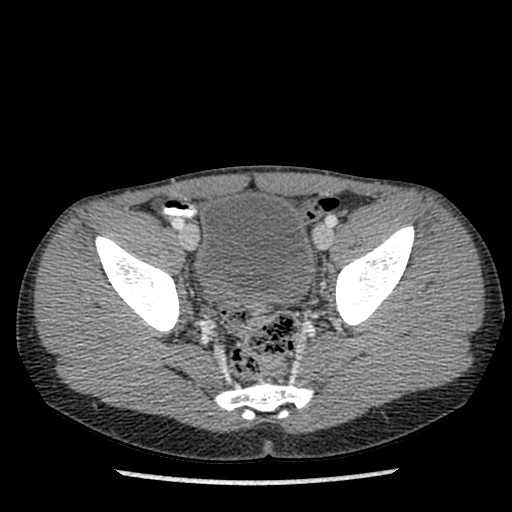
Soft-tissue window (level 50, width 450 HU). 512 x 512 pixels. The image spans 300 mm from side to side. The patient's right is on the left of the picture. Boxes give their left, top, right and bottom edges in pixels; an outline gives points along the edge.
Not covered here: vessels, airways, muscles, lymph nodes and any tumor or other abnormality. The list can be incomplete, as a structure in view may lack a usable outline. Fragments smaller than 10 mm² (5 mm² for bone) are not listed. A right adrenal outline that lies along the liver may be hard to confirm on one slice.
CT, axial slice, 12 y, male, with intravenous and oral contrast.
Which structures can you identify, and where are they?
Small intestine: left=155, top=198, right=197, bottom=216. Large intestine at left=216, top=302, right=275, bottom=336; left=300, top=196, right=340, bottom=225. Urinary bladder at outline (252, 192) (286, 200) (307, 236) (313, 258) (311, 282) (304, 296) (293, 303) (213, 298) (203, 292) (196, 277) (194, 263) (203, 238) (200, 209) (218, 198). Rectum at outline (281, 311) (290, 312) (297, 319) (299, 326) (296, 346) (283, 379) (262, 382) (244, 380) (235, 376) (228, 366) (230, 352) (258, 322). The bones are at outline (98, 237) (111, 240) (135, 258) (162, 270) (172, 279) (177, 293) (179, 312) (176, 322) (170, 329) (161, 331) (149, 325) (114, 289) (96, 247); left=216, top=384, right=311, bottom=411; left=243, top=410, right=253, bottom=419; outline (407, 226) (413, 230) (413, 240) (399, 280) (368, 317) (354, 325) (347, 323) (340, 315) (336, 303) (338, 275) (345, 266) (372, 251); left=493, top=256, right=508, bottom=257. The skin surface is at outline (247, 165) (301, 166) (426, 186) (439, 192) (461, 211) (492, 256) (509, 256) (493, 259) (503, 297) (503, 317) (495, 344) (474, 388) (453, 413) (405, 439) (356, 455) (322, 461) (265, 459) (216, 464) (181, 461) (133, 449) (72, 422) (45, 400) (18, 349) (16, 310) (28, 262) (54, 221) (70, 205) (87, 196) (201, 170).